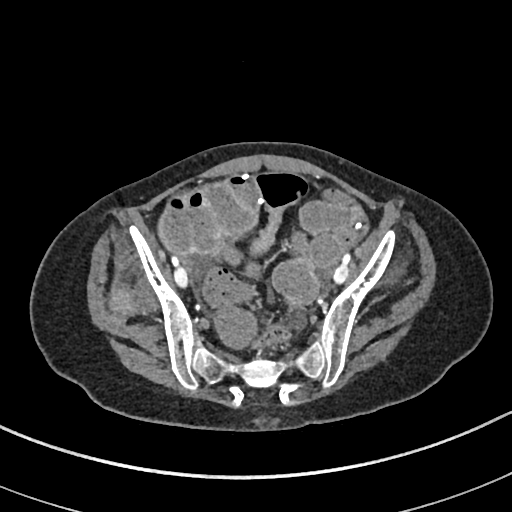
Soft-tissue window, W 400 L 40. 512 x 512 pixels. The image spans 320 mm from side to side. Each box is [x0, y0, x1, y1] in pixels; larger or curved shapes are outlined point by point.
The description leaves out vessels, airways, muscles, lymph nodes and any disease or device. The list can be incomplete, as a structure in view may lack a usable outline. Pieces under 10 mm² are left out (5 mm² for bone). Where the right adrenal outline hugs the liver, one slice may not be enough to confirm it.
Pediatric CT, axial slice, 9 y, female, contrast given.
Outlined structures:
| Label | Position |
|---|---|
| Small intestine | outline 229,245 236,246 243,253 244,257 239,266 234,266 227,263 218,263 214,259 224,250 226,246; [242, 230, 257, 240] |
| Large intestine | outline 270,172 303,176 307,181 307,192 284,212 274,243 264,257 261,279 237,272 248,265 251,258 249,246 266,226 263,201 258,204 257,224 218,253 177,255 164,246 158,227 167,202 175,194 240,174; outline 213,266 223,267 234,277 249,284 254,289 253,298 239,303 243,310 255,317 258,328 257,335 243,348 228,347 221,340 215,328 212,311 202,296 202,279; outline 331,187 343,190 357,200 369,220 369,229 366,236 342,256 330,282 314,302 307,308 297,308 276,291 272,272 288,256 292,233 299,230 300,207 309,201 316,201 |
| Rectum | outline 273,325 285,328 290,333 290,337 287,340 274,345 262,348 253,348 251,344 268,327 |
| Bones | outline 131,226 134,226 145,240 162,277 184,305 191,322 193,344 191,346 189,370 197,384 193,389 187,389 172,369 162,306 146,275 130,233; outline 316,342 323,352 323,365 317,375 306,376 299,367 283,367 275,381 267,386 252,386 241,375 229,373 214,382 208,383 194,365 194,356 199,348 203,348 213,357 223,358 225,362 236,365 248,364 256,360 281,363 288,360 296,360 299,353 302,353; [230, 387, 243, 405]; [279, 383, 297, 403]; outline 389,231 394,234 389,260 378,280 368,290 358,306 348,339 343,367 331,386 325,389 323,382 328,369 328,361 322,342 324,320 334,300 363,271 383,237 |
| Skin surface | outline 238,142 293,142 313,146 407,186 449,211 476,243 491,278 491,318 473,350 433,386 410,400 352,419 262,435 204,433 129,419 101,408 78,386 59,375 41,353 29,315 34,278 53,240 74,218 109,193 208,148 |